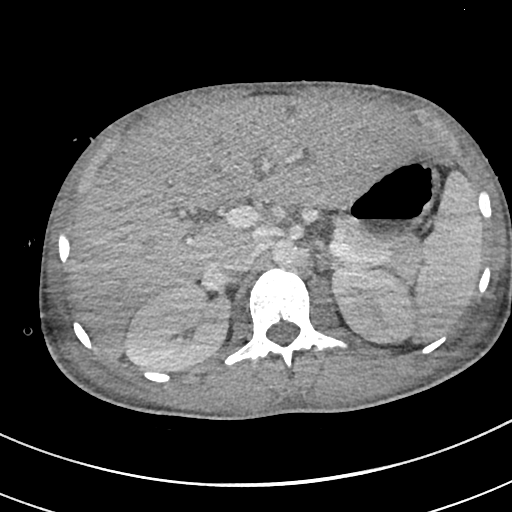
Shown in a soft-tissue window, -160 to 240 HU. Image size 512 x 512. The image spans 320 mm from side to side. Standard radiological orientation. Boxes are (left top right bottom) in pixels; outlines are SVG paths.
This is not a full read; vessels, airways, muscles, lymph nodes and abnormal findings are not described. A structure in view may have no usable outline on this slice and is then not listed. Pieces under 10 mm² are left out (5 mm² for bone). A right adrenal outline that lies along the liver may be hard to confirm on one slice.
CT, axial slice, boy aged 16, with contrast.
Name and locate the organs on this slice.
Spinal canal: (270 322 295 344). Liver at outline M270 95L344 100L391 110L432 135L447 150L453 162L445 165L416 157L397 163L383 171L342 208L299 206L257 198L243 199L215 210L198 206L178 207L176 215L183 220L201 224L220 223L244 234L250 243L249 254L235 270L207 271L190 284L162 288L151 294L132 314L121 353L115 357L107 355L90 336L78 314L71 255L77 216L100 171L125 139L149 124L196 108Z. The spleen is at outline M455 170L472 185L479 212L481 249L477 281L466 306L444 334L432 341L414 343L412 338L417 327L415 287L424 256V241L435 228L446 181Z. Stomach: outline M420 159L435 166L439 175V187L435 203L417 227L386 237L368 234L351 224L347 209L360 194L390 169Z. The pancreas is at (391 233 422 284). Right kidney at outline M191 285L198 286L208 300L224 296L229 302L226 334L220 347L201 363L180 371H155L134 363L126 354L125 341L136 312L158 292Z. The left kidney is at outline M350 263L368 271L382 269L405 284L413 302L415 316V326L410 335L396 342H381L363 337L348 325L336 301L332 284L334 272Z. Skeleton at (59 236 69 261); (74 323 90 347); (144 372 168 382); outline M275 268L294 273L303 282L308 294V315L312 327L344 345L319 349L312 344L309 348L294 349L289 365L279 352L272 351L255 359L249 357L227 364L226 359L246 345L253 336L251 291L264 273Z with a hole M281 317L300 327L298 336L286 347L270 341L265 335L266 330Z; (423 337 445 353); (478 193 491 216); (479 268 489 291). Outer skin contour at outline M279 80L354 82L411 92L438 105L466 130L485 155L510 204V320L489 349L454 377L410 397L356 411L283 413L251 419H198L133 411L86 392L59 368L40 331L38 293L42 243L54 200L68 172L97 134L122 116L154 100L204 86Z.